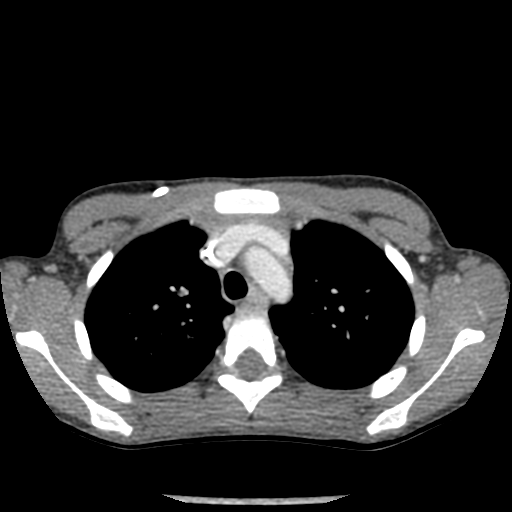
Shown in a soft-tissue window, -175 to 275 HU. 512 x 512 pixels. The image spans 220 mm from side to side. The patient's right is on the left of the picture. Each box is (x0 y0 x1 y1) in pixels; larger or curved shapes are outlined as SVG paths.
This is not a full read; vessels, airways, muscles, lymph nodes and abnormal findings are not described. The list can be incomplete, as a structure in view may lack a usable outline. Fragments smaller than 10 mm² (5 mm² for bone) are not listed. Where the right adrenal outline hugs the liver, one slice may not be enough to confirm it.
Transverse CT slice, 5-year-old boy, IV and oral contrast given.
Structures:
[{"structure": "right lung", "location": ["outline M181 221L205 235L197 251L198 257L217 274L219 293L232 306V311L221 320L223 337L211 359L194 377L175 387L139 391L116 379L95 354L85 323L86 306L103 274L127 245Z with a hole M171 285H183L189 293L180 298L169 290Z"]},
{"structure": "thymus", "location": ["outline M227 214H257L284 217L289 220V232L286 235L273 226L259 223H239L216 229H212L210 227V224L214 219Z"]},
{"structure": "spinal canal", "location": ["outline M245 350H254L260 355L263 361L264 368L262 372L258 375L253 377H244L237 373L236 361L238 356Z"]},
{"structure": "esophagus", "location": ["(240 290 268 307)"]},
{"structure": "left lung", "location": ["outline M317 220L352 230L376 246L404 280L413 303V321L401 352L385 372L360 387H324L306 379L289 362L286 350L272 327L270 310L286 305L294 296L292 234Z"]},
{"structure": "skeleton", "location": ["outline M32 330L41 334L47 344L49 353L54 363L78 389L97 404L115 412L131 427V431L128 435L116 430L102 429L95 426L91 422L90 410L85 402L60 377L48 360L37 350L21 345L17 341L16 334L18 332Z", "(74 320 91 359)", "(87 252 112 286)", "(97 375 129 402)", "outline M232 189H258L273 192L278 198L279 209L273 213H220L214 207L215 195L218 192Z", "outline M225 374L235 376L237 379L246 382H260L264 378L271 377L274 375H278L281 379L279 384L265 394L257 402L250 412L232 392L220 384L218 378L221 375Z", "outline M250 316L254 318H263L271 334L275 354V361L272 365L266 363L261 354L250 346L245 348L230 365L223 362L230 328L236 321L248 319Z", "outline M465 328L480 330L484 334V338L480 342L471 343L464 346L454 355L442 372L412 402L407 410L406 420L402 425L396 428L381 429L372 434L369 433L367 429L368 426L381 413L407 399L418 391L434 375L451 351L456 336Z", "outline M399 367H402L405 370V374L401 381L389 393L381 397H374L372 395L373 388L377 380Z", "(385 245 413 282)", "(409 316 425 354)"]},
{"structure": "outer skin contour", "location": ["outline M324 174L370 175L405 186L426 204L452 241L487 255L510 276V305L491 355L472 391L457 408L407 435L378 443L228 436L167 441L132 448L112 445L88 435L54 412L24 364L1 305L2 258L42 251L50 243L66 207L82 193L105 184L204 176Z"]}]